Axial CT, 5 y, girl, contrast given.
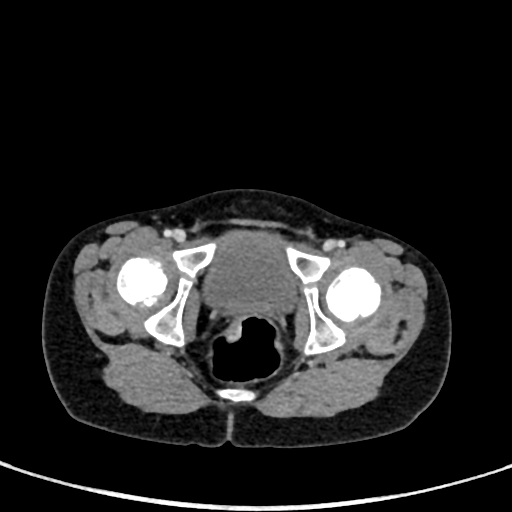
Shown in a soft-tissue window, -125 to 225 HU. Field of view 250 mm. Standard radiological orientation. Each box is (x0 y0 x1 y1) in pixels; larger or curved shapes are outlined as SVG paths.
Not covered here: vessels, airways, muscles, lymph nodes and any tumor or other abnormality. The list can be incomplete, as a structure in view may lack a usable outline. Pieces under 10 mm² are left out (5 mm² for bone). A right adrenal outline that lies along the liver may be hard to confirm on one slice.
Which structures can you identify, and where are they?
[{"structure": "right femoral head", "location": ["(118 256 167 307)"]},
{"structure": "urinary bladder", "location": ["outline M234 229L281 236L296 288L291 298L240 308L214 307L204 301L203 285L212 262L225 234Z"]},
{"structure": "rectum", "location": ["outline M245 312L265 314L275 322L282 341L283 366L278 374L266 381L231 387L211 377L207 350L212 338L226 328L234 316Z"]},
{"structure": "left femoral head", "location": ["(327 268 380 321)"]},
{"structure": "other bones", "location": ["outline M182 279H185L190 283L185 301L181 308V328L183 331V339L180 344L166 343L150 333L147 330L145 323L150 317L170 305L175 300L178 287Z", "(174 244 214 275)", "(221 390 251 400)", "(288 249 329 283)", "outline M309 288H314L317 291V304L319 311L339 328L344 336V341L340 345L317 353H308L306 351V344L311 328V314L305 293V290Z"]},
{"structure": "skin surface", "location": ["outline M239 188L295 196L344 218L382 230L416 248L435 266L445 284L450 304L449 364L435 398L407 426L382 437L324 447L255 449L234 446L227 440L214 448H203L193 443L185 446L155 443L91 427L66 411L51 383L42 349L44 295L50 271L61 250L79 232L102 220L168 206L210 192Z"]}]